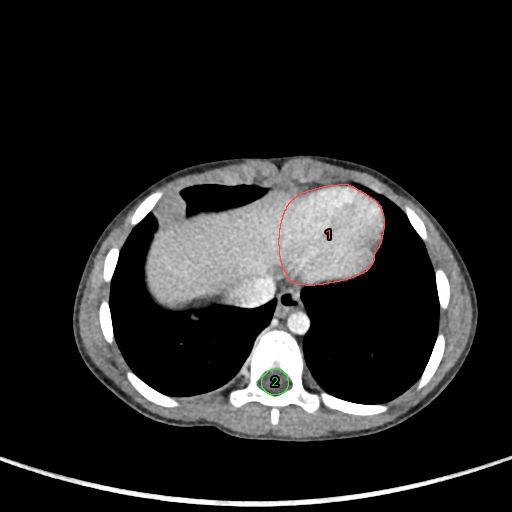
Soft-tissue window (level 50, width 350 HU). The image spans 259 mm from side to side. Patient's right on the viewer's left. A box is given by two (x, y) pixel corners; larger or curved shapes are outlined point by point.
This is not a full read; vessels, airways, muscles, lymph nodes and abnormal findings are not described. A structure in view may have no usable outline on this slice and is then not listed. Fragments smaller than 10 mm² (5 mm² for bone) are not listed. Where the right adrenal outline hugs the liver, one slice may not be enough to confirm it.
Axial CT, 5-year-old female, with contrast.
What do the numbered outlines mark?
1: heart
2: spinal canal
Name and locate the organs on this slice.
- Right lung: outline (148, 215) (153, 217) (156, 226) (150, 232) (143, 255) (141, 290) (150, 306) (167, 314) (184, 314) (190, 322) (198, 322) (205, 311) (214, 308) (253, 310) (271, 302) (274, 304) (269, 322) (255, 336) (235, 374) (213, 389) (191, 395) (170, 395) (155, 389) (129, 365) (116, 340) (110, 310) (112, 278) (126, 241); outline (205, 185) (253, 186) (261, 189) (262, 192) (259, 196) (250, 201) (240, 203) (238, 205) (189, 211) (188, 202) (183, 197) (182, 192) (193, 186)
- Liver: outline (274, 190) (290, 196) (276, 231) (276, 253) (282, 277) (244, 281) (216, 300) (193, 308) (171, 309) (155, 300) (146, 280) (145, 264) (152, 240) (159, 230) (199, 215) (240, 208)
- Spinal canal: outline (271, 369) (280, 369) (287, 375) (288, 386) (284, 392) (279, 394) (270, 394) (262, 388) (262, 376) (268, 370)
- Esophagus: outline (285, 291) (296, 291) (299, 295) (299, 299) (304, 309) (303, 311) (290, 312) (283, 318) (278, 318) (274, 316) (278, 295) (281, 292)
- Heart: outline (338, 184) (353, 186) (381, 206) (384, 228) (374, 260) (366, 271) (347, 279) (314, 285) (294, 283) (284, 271) (279, 256) (279, 228) (284, 210) (302, 192)
- Left lung: outline (379, 197) (387, 199) (405, 215) (423, 244) (435, 278) (437, 331) (423, 370) (405, 390) (386, 401) (358, 403) (328, 392) (310, 370) (304, 354) (304, 338) (312, 326) (312, 319) (303, 295) (311, 289) (345, 296) (376, 265) (386, 240) (386, 214)
- Bones: (100, 304)-(111, 340); (104, 249)-(117, 279); outline (131, 374) (152, 389) (172, 400) (174, 404) (171, 406) (160, 405) (146, 398) (134, 387) (130, 381) (129, 376); (132, 194)-(159, 222); outline (273, 331) (290, 335) (297, 344) (301, 357) (301, 385) (307, 393) (318, 399) (318, 405) (313, 411) (307, 411) (294, 403) (279, 406) (275, 422) (272, 421) (273, 408) (270, 405) (258, 401) (248, 401) (236, 406) (231, 401) (234, 392) (245, 389) (250, 383) (252, 355) (261, 337) with a hole (275, 363) (290, 377) (293, 384) (289, 390) (278, 396) (272, 396) (256, 385) (256, 380) (261, 374); outline (324, 395) (328, 395) (355, 404) (381, 406) (383, 410) (378, 413) (370, 415) (357, 415) (347, 413) (335, 409) (326, 404) (322, 399); (407, 210)-(425, 236); outline (440, 337) (443, 339) (443, 354) (435, 371) (429, 380) (422, 385) (422, 376) (430, 359) (434, 346) (438, 338); (436, 271)-(449, 306)
- Skin surface: outline (295, 155) (337, 158) (371, 168) (412, 196) (442, 227) (467, 268) (476, 297) (475, 333) (462, 365) (446, 387) (422, 409) (388, 429) (353, 438) (314, 442) (254, 441) (212, 429) (170, 425) (143, 415) (116, 396) (91, 372) (76, 344) (74, 302) (84, 267) (96, 242) (121, 210) (148, 187) (170, 174) (220, 160)